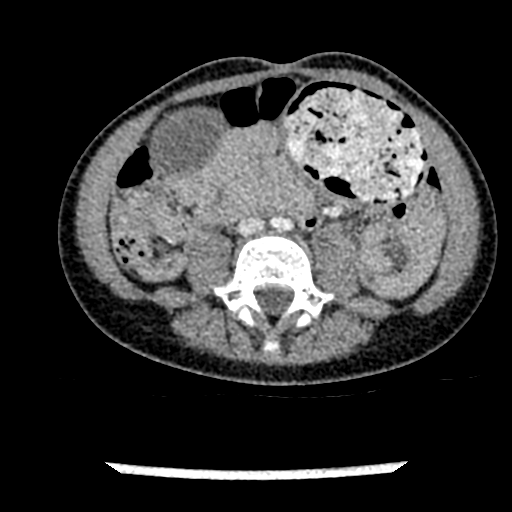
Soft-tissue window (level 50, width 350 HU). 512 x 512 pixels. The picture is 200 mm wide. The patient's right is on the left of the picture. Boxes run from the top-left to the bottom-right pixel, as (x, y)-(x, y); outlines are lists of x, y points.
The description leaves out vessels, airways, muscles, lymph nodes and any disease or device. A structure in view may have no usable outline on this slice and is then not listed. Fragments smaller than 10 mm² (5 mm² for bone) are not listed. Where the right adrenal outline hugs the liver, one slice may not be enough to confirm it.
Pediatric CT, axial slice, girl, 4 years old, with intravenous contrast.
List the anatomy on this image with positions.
Small intestine: outline (262, 125) (274, 126) (284, 156) (320, 197) (323, 222) (339, 222) (356, 232) (367, 224) (366, 208) (390, 205) (414, 194) (432, 164) (443, 184) (447, 220) (439, 257) (423, 283) (404, 297) (389, 299) (377, 295) (364, 286) (357, 264) (347, 252) (303, 229) (286, 215) (255, 215) (226, 225) (196, 226) (192, 211) (176, 201) (164, 178) (184, 178) (199, 172) (215, 158) (231, 130) (241, 131). Large intestine: outline (140, 144) (148, 146) (151, 163) (172, 194) (170, 208) (186, 220) (192, 230) (182, 270) (175, 278) (166, 281) (145, 281) (135, 277) (118, 262) (112, 250) (112, 183) (124, 159); outline (272, 75) (287, 75) (300, 82) (318, 78) (349, 81) (380, 92) (405, 107) (415, 119) (428, 152) (427, 167) (419, 186) (409, 195) (391, 203) (368, 205) (348, 201) (317, 188) (304, 178) (286, 155) (273, 123) (232, 128) (218, 107) (219, 95) (229, 88) (253, 84). Urinary bladder at outline (193, 107) (211, 108) (219, 112) (226, 126) (224, 138) (213, 157) (197, 171) (182, 176) (166, 175) (158, 170) (152, 159) (152, 137) (158, 126) (170, 115). Bones at outline (265, 236) (282, 237) (295, 243) (309, 262) (313, 285) (320, 292) (332, 295) (321, 305) (315, 316) (302, 308) (288, 313) (294, 290) (285, 284) (266, 281) (262, 285) (256, 285) (252, 292) (259, 307) (258, 311) (247, 304) (232, 310) (215, 292) (215, 288) (225, 287) (233, 280) (242, 248) (249, 241); (239, 307)-(253, 324); (297, 314)-(309, 325). The skin surface is at outline (327, 52) (360, 56) (390, 70) (450, 122) (475, 157) (493, 202) (497, 249) (489, 285) (471, 317) (442, 346) (413, 363) (368, 377) (298, 387) (255, 386) (198, 375) (144, 357) (107, 336) (87, 316) (72, 293) (58, 248) (57, 225) (62, 197) (70, 174) (86, 147) (129, 106) (196, 66) (231, 57) (283, 64).